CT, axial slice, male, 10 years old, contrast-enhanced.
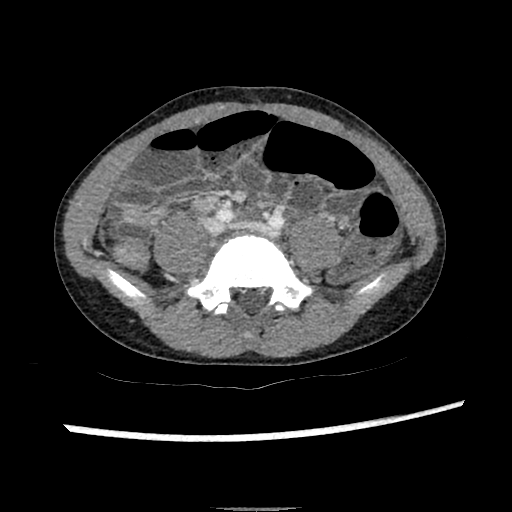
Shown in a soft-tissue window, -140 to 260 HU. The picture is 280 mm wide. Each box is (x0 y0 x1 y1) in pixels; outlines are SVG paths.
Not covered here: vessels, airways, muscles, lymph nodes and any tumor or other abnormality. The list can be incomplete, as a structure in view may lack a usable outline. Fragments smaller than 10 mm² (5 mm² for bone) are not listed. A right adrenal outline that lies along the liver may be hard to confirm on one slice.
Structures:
[{"structure": "small intestine", "location": ["outline M247 109L265 110L281 116L267 133L259 155V161L267 172L315 178L331 192L351 193L366 188L357 201L353 226L343 217L330 213L289 222L283 217L286 205L281 202L276 203L271 211H261L263 221L235 222L233 204H243L247 194L241 189H202L195 194L189 209L166 215L152 236H128L117 240L108 250L103 247L99 237L103 211L118 183L149 141L173 130L197 126Z"]},
{"structure": "large intestine", "location": ["(112 238 149 273)", "outline M280 120L296 121L349 140L373 163L376 171L373 181L360 189L335 191L313 176L270 171L263 165L261 155L271 130Z", "outline M374 187L388 194L399 212L403 225L401 242L394 255L375 269L346 283H329L325 278V271L342 261L340 249L356 225L360 201Z"]},
{"structure": "bones", "location": ["outline M110 270L129 282L143 294V296L134 297L127 295L112 281L109 275Z", "outline M245 235L262 237L271 242L283 254L295 277L311 289L296 307L286 306L278 301L271 304L273 288L270 286H231L228 289L230 300L224 313H216L214 307L207 309L198 297L188 293L189 288L205 278L220 248L229 240Z", "outline M379 277L380 278L378 281V285L370 289L364 290L362 292L360 291L361 289Z"]},
{"structure": "skin surface", "location": ["outline M220 86L286 87L326 98L372 127L422 177L441 211L445 252L433 291L419 312L403 327L371 345L306 364L197 365L133 351L102 333L78 309L64 286L54 250L56 215L67 189L103 148L143 117L178 96Z"]}]